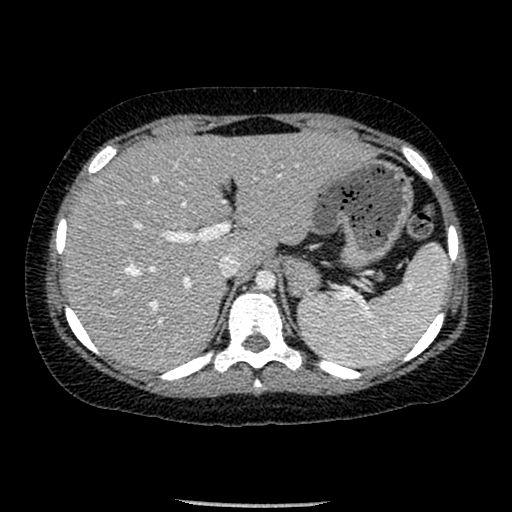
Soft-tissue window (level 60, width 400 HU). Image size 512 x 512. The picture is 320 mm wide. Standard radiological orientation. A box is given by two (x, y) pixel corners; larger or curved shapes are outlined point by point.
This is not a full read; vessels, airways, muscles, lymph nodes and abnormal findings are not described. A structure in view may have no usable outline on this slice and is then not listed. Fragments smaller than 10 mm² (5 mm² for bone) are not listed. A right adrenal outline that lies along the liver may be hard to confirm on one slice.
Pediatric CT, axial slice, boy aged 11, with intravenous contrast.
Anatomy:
Spinal canal: (245, 335)-(266, 351). Liver at outline (201, 135) (224, 138) (321, 135) (356, 142) (378, 154) (330, 175) (316, 186) (307, 206) (306, 229) (300, 240) (293, 244) (262, 242) (247, 254) (225, 291) (205, 346) (196, 355) (177, 366) (157, 371) (125, 365) (95, 343) (66, 301) (61, 266) (72, 214) (91, 178) (131, 146) (151, 138). Spleen at outline (429, 242) (437, 242) (445, 250) (449, 282) (439, 311) (410, 350) (382, 365) (352, 369) (324, 359) (306, 344) (300, 334) (296, 312) (303, 297) (320, 292) (352, 303) (369, 303) (400, 283) (414, 254). Stomach at (274, 254)-(322, 297); outline (375, 159) (385, 160) (403, 170) (412, 189) (411, 208) (399, 236) (384, 254) (362, 267) (348, 269) (339, 263) (346, 241) (344, 223) (326, 233) (314, 231) (309, 224) (309, 203) (328, 178). The large intestine is at (406, 204)-(434, 242). Bones at (56, 220)-(66, 252); outline (67, 308) (69, 308) (76, 315) (88, 335) (90, 341) (95, 346) (97, 350) (96, 351) (93, 351) (83, 344) (73, 332) (66, 317); outline (108, 146) (114, 149) (115, 153) (102, 167) (94, 172) (91, 172) (89, 170) (90, 164) (94, 158); outline (208, 354) (211, 354) (209, 360) (206, 361) (199, 369) (188, 375) (171, 380) (165, 379) (162, 376) (174, 368) (187, 363) (195, 358) (204, 358); outline (245, 294) (262, 294) (271, 299) (281, 321) (281, 335) (284, 343) (297, 352) (301, 358) (300, 364) (295, 369) (275, 359) (267, 361) (260, 367) (254, 367) (242, 360) (230, 364) (223, 371) (215, 367) (216, 357) (231, 343) (230, 311) (234, 302) with a hole (258, 332) (269, 340) (269, 347) (258, 353) (245, 350) (240, 343) (250, 333); outline (324, 361) (351, 369) (357, 372) (359, 375) (354, 378) (341, 378) (334, 376) (321, 367); outline (404, 148) (412, 150) (425, 162) (431, 172) (431, 177) (429, 178) (423, 175) (410, 163) (404, 153); outline (440, 314) (442, 316) (441, 326) (435, 337) (418, 354) (409, 359) (405, 359) (435, 318); (448, 226)-(458, 259). The skin surface is at outline (196, 86) (313, 86) (354, 90) (399, 104) (431, 130) (473, 196) (483, 223) (491, 265) (493, 295) (487, 344) (477, 371) (461, 390) (435, 403) (412, 405) (356, 419) (225, 427) (179, 423) (103, 409) (81, 401) (57, 382) (34, 341) (24, 293) (28, 235) (46, 186) (76, 136) (108, 108) (142, 94).